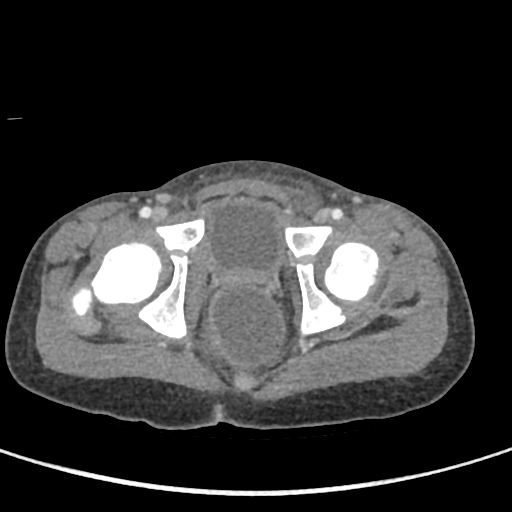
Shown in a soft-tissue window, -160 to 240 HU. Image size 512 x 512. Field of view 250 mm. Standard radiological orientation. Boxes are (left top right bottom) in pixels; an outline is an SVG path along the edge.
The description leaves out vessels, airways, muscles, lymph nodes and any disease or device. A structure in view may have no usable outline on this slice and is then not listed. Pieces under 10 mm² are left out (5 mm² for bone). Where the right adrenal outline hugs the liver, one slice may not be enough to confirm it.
Axial CT, girl, 5 years old, with contrast.
Structures:
Urinary bladder: outline M229 198H253L269 204L277 212L283 231V251L281 262L275 271L227 274L213 262L207 246L206 223L214 205Z
Rectum: outline M236 284L254 286L265 292L278 305L285 320V340L280 353L272 360L254 367H240L229 362L217 347L208 321L212 295L220 288Z
Uterus and cervix: (224 276 265 283)
Right proximal femur: outline M128 242L145 244L155 252L160 266V279L157 286L148 297L139 302L109 304L94 299L88 311L79 315L73 305L76 292L90 285L110 249Z
Left femoral head: outline M346 242H357L367 245L378 256L377 278L369 287L367 294L357 300H345L334 296L326 287L324 280L333 252L338 246Z
Other bones: outline M172 255L179 257L185 256L187 258L183 299L185 334L181 337H170L156 331L139 316L140 311L156 299L171 284L174 275Z; (156 219 204 251); (285 226 331 257); outline M298 264L304 266L307 264L312 265L313 282L315 286L340 309V314L345 318L341 323L320 331L311 333L302 332L303 300L296 267Z
Outer skin contour: outline M234 160H263L291 165L359 192L389 200L416 214L440 236L461 274L474 325L471 359L461 377L441 398L393 417L340 425L277 431L218 425L161 431L61 405L36 395L15 379L2 353V335L22 267L41 234L66 213L101 196L152 188L189 170Z